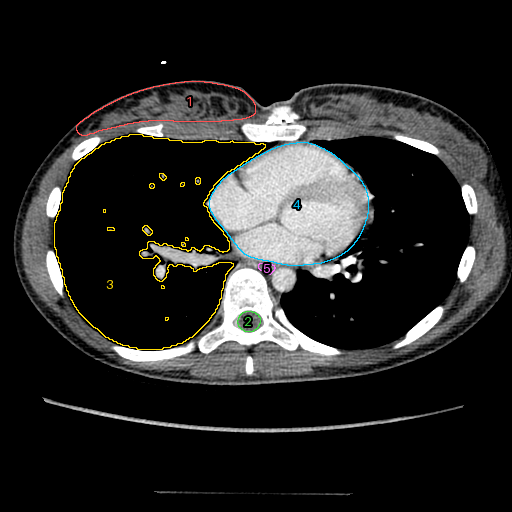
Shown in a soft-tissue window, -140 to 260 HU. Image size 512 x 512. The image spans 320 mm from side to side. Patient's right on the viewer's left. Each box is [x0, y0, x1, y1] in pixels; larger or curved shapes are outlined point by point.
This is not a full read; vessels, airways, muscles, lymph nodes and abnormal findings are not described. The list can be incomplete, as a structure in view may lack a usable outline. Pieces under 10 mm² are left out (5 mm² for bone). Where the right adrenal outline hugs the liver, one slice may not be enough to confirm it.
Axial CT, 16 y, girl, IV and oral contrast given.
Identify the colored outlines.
1: right breast
2: spinal canal
3: right lung
4: heart
5: esophagus
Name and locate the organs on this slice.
Right lung: outline 129,134 183,142 232,140 265,144 258,153 228,171 213,186 203,203 227,237 227,251 208,245 200,251 193,247 187,251 149,241 147,248 139,252 143,258 155,255 159,258 153,274 160,281 166,276 169,264 190,266 195,271 218,262 233,263 225,275 219,304 209,320 192,337 162,349 122,345 93,327 78,312 68,295 54,247 54,222 74,165 101,144
Right breast: outline 184,81 212,82 238,88 253,100 255,113 242,119 221,121 140,121 87,135 81,135 76,130 76,125 84,118 123,96 153,86
Heart: outline 296,142 308,142 324,148 359,177 368,196 365,224 347,251 321,263 287,265 250,257 237,247 213,216 209,208 210,196 223,178 246,162 272,148
Spinal canal: [237, 311, 260, 331]
Esophagus: [258, 262, 275, 274]
Left lung: outline 368,137 400,142 432,154 447,169 459,187 467,213 467,240 449,290 404,333 372,347 337,347 301,331 288,318 282,297 299,283 300,271 328,282 338,275 352,284 362,280 367,265 364,262 366,256 362,254 374,226 376,196 351,163 323,144 with a hole 416,241 428,244 421,248 406,247 with a hole 330,291 336,293 333,301 327,295
Left breast: outline 320,85 392,89 447,108 484,141 493,163 491,178 488,181 478,179 446,150 427,139 299,113 294,104 297,95
Bones: [46, 188, 60, 216]; outline 49,251 51,251 55,256 59,268 62,280 61,293 59,293 54,287 47,270 46,256; outline 93,137 99,138 98,143 91,150 79,158 74,159 72,157 72,154 75,148 83,141; outline 189,344 191,344 192,347 189,351 184,354 177,355 172,358 155,361 130,360 120,355 114,349 114,347 122,347 141,351 162,351 174,348 184,348; [138, 124, 162, 135]; outline 244,269 257,272 265,281 272,304 271,317 280,326 291,334 293,332 276,315 279,310 294,328 310,339 335,349 338,353 326,355 311,352 299,344 295,349 289,350 271,340 249,344 226,340 207,353 201,351 198,345 200,340 223,323 223,301 229,278 with a hole 249,309 256,311 263,320 263,325 253,332 242,331 232,323 241,312; [242, 123, 305, 141]; [245, 357, 253, 373]; outline 438,307 442,309 442,313 439,319 426,332 409,343 399,347 395,346 405,339 408,332 414,326; outline 398,135 425,141 434,146 438,152 433,153 426,151 404,141 401,141 396,138 396,136; [458, 247, 475, 281]; [462, 185, 477, 213]
Skin surface: outline 183,80 231,84 264,104 278,102 320,84 365,84 411,92 451,110 480,136 495,167 510,214 510,284 475,324 447,345 411,363 360,377 249,386 197,385 133,375 91,358 45,319 22,286 13,250 18,209 40,164 88,114 130,92